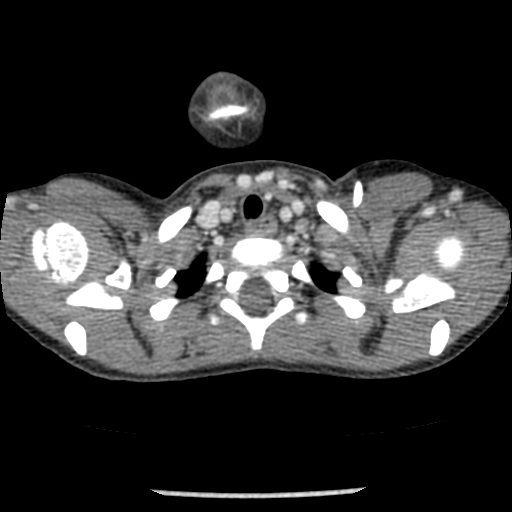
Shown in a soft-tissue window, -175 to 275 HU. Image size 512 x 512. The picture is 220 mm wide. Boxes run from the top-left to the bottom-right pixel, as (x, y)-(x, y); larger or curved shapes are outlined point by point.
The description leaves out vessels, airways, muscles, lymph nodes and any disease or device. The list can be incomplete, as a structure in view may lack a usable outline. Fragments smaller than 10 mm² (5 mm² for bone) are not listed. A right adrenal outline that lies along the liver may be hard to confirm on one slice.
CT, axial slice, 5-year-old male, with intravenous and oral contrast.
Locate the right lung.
At (174, 253)-(207, 299).
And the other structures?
- Spinal canal: (240, 279)-(273, 314)
- Left lung: (311, 265)-(336, 291)
- Esophagus: (243, 215)-(277, 236)
- Skeleton: outline (58, 222) (67, 223) (75, 228) (84, 238) (88, 249) (87, 260) (83, 270) (73, 281) (66, 283) (57, 282) (52, 278) (54, 269) (49, 262) (46, 269) (38, 269) (32, 253) (32, 239) (35, 232) (41, 230) (45, 234) (52, 225); (64, 321)-(86, 354); (66, 282)-(122, 309); (105, 261)-(130, 289); (150, 298)-(177, 320); (155, 268)-(175, 288); outline (185, 207) (189, 207) (191, 209) (189, 217) (186, 222) (173, 237) (161, 242) (158, 238) (158, 232) (162, 222) (167, 217); (207, 262)-(223, 281); (210, 106)-(245, 118); (210, 317)-(219, 325); outline (285, 297) (290, 298) (293, 302) (292, 309) (274, 320) (265, 329) (261, 341) (261, 346) (258, 349) (254, 349) (252, 347) (250, 333) (246, 327) (237, 318) (225, 311) (220, 305) (223, 299) (229, 298) (232, 299) (239, 306) (246, 316) (250, 318) (265, 318) (274, 310) (278, 302); (225, 271)-(247, 296); (232, 237)-(282, 267); (262, 270)-(288, 292); (292, 260)-(310, 281); (297, 313)-(306, 323); (317, 201)-(348, 232); (334, 296)-(364, 318); (343, 266)-(361, 287); (385, 279)-(402, 292); (392, 274)-(454, 312); (429, 319)-(449, 355); (435, 237)-(462, 267)
- Outer skin contour: outline (218, 73) (234, 74) (247, 80) (263, 98) (264, 119) (251, 147) (257, 156) (327, 173) (340, 173) (375, 160) (402, 160) (468, 182) (493, 196) (510, 213) (511, 278) (510, 301) (489, 328) (446, 363) (404, 377) (356, 379) (252, 370) (165, 382) (118, 381) (92, 375) (66, 362) (25, 332) (1, 304) (1, 207) (16, 192) (65, 174) (102, 174) (150, 192) (164, 193) (213, 165) (222, 153) (195, 129) (189, 106) (197, 87)